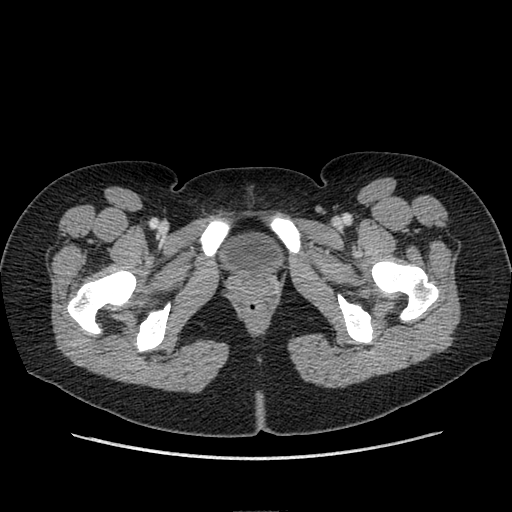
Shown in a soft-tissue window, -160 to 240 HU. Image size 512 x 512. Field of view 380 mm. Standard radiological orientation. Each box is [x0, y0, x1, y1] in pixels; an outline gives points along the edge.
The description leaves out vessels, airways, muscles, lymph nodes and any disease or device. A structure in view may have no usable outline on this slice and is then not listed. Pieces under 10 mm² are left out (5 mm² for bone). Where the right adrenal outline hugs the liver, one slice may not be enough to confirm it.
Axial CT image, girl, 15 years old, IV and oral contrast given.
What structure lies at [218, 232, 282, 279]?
Urinary bladder.
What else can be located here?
Rectum: [246, 299, 260, 316]
Right proximal femur: outline 119,271 126,271 133,275 135,278 135,286 127,300 123,303 106,303 96,311 94,320 99,329 99,333 90,332 77,322 68,311 67,306 69,302 78,295 78,291 84,284
Left proximal femur: outline 382,261 405,267 420,268 425,274 427,281 437,289 437,295 434,301 416,318 405,321 401,317 401,313 408,306 409,302 409,296 405,292 388,292 382,289 375,281 372,275 372,268 376,263
Other bones: outline 168,304 170,305 170,309 168,312 168,318 166,320 166,327 163,339 155,347 140,351 136,343 136,338 140,330 140,325 152,312 162,310; [201, 221, 227, 256]; [272, 218, 299, 252]; outline 339,295 349,304 359,306 369,315 370,324 372,328 372,338 368,342 356,341 349,335 342,311 339,306
Skin surface: outline 354,152 394,152 432,160 466,182 487,208 510,255 511,272 510,293 499,332 493,349 483,361 425,397 360,425 309,435 257,433 248,437 200,437 137,425 88,405 29,371 18,349 2,297 0,258 17,220 50,183 85,166 125,160 161,164 181,180 214,170 256,166 284,168 316,176 334,158